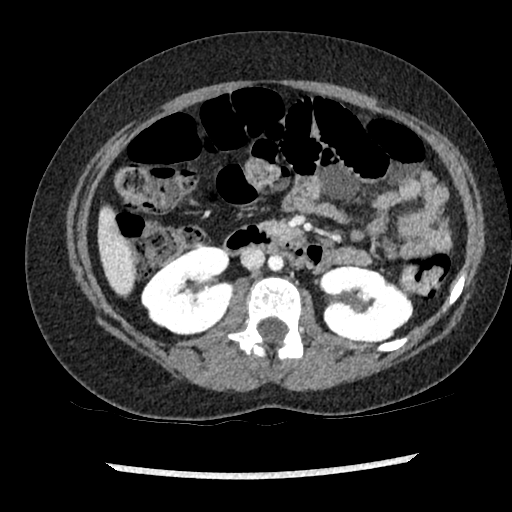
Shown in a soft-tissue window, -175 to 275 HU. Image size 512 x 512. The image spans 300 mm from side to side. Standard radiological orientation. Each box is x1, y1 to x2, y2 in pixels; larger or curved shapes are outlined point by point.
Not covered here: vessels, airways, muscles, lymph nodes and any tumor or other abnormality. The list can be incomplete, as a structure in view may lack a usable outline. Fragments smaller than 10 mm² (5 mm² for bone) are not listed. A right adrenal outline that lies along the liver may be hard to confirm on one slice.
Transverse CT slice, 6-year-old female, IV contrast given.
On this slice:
- Liver: x1=98 y1=207 x2=134 y2=294
- Large intestine: outline [255, 84, 273, 88, 286, 99, 284, 131, 276, 144, 291, 170, 289, 185, 282, 191, 267, 192, 252, 203, 230, 205, 217, 197, 214, 177, 222, 164, 241, 162, 248, 148, 231, 153, 209, 153, 190, 163, 199, 171, 196, 187, 173, 210, 154, 218, 174, 226, 196, 224, 212, 240, 174, 256, 136, 287, 132, 243, 121, 235, 115, 218, 122, 205, 122, 197, 112, 183, 115, 168, 125, 162, 125, 144, 141, 128, 170, 111, 192, 112, 208, 98]; x1=398 y1=251 x2=452 y2=300
- Right kidney: outline [204, 246, 224, 251, 228, 257, 227, 266, 219, 274, 207, 279, 187, 279, 182, 289, 191, 294, 227, 282, 231, 287, 227, 306, 223, 315, 207, 329, 188, 335, 174, 333, 149, 318, 148, 309, 141, 299, 142, 292, 152, 277, 167, 264]
- Duodenum: outline [249, 223, 256, 223, 263, 230, 279, 239, 291, 240, 299, 235, 303, 236, 305, 238, 303, 255, 294, 260, 290, 260, 281, 254, 272, 254, 255, 247, 248, 247, 237, 256, 231, 256, 223, 247, 225, 238, 232, 231]
- Spinal canal: x1=256 y1=316 x2=288 y2=343
- Pancreas: x1=261 y1=219 x2=299 y2=238
- Small intestine: outline [306, 94, 339, 101, 365, 117, 384, 116, 397, 120, 421, 137, 427, 147, 430, 168, 449, 187, 453, 231, 446, 248, 390, 261, 376, 244, 359, 244, 351, 239, 351, 230, 375, 215, 370, 201, 391, 186, 389, 181, 362, 183, 358, 188, 359, 197, 343, 208, 351, 217, 344, 223, 299, 211, 287, 212, 282, 208, 292, 186, 293, 172, 279, 144, 286, 133, 290, 104]; x1=305 y1=242 x2=373 y2=272
- Left kidney: outline [343, 266, 360, 267, 376, 272, 409, 298, 412, 305, 411, 315, 393, 330, 391, 336, 377, 342, 353, 340, 337, 334, 326, 324, 324, 311, 330, 304, 343, 302, 357, 312, 364, 312, 373, 301, 359, 289, 330, 294, 322, 288, 322, 276]
- Bones: outline [267, 278, 286, 280, 295, 287, 299, 294, 300, 314, 297, 325, 303, 349, 299, 358, 280, 358, 278, 355, 279, 349, 285, 344, 284, 339, 289, 328, 284, 321, 274, 315, 264, 317, 256, 324, 256, 329, 262, 338, 256, 344, 263, 349, 263, 355, 255, 354, 252, 348, 247, 353, 240, 347, 238, 341, 228, 337, 229, 334, 242, 332, 247, 327, 248, 302, 251, 291, 258, 282]; x1=378 y1=338 x2=406 y2=350; x1=449 y1=276 x2=464 y2=303
- Skin surface: outline [257, 30, 305, 32, 360, 42, 401, 58, 440, 85, 478, 131, 495, 168, 510, 213, 510, 282, 492, 321, 468, 356, 443, 380, 399, 403, 345, 417, 275, 408, 186, 423, 134, 415, 104, 402, 85, 388, 56, 358, 40, 331, 28, 296, 24, 264, 26, 233, 34, 197, 48, 164, 74, 123, 124, 72, 151, 56, 186, 42, 218, 34]